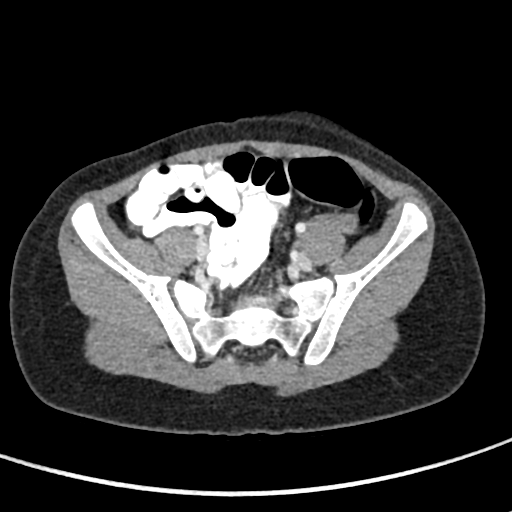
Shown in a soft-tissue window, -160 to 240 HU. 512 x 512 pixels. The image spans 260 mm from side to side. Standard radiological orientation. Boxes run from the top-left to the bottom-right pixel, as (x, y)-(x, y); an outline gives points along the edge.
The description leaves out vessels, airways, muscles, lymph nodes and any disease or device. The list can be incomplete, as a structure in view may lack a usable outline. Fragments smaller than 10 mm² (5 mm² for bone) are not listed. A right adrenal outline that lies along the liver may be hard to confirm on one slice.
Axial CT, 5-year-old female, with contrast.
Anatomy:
Small intestine: outline (243, 149) (270, 153) (284, 159) (291, 198) (289, 205) (281, 210) (263, 263) (242, 284) (225, 290) (214, 285) (205, 274) (209, 249) (207, 225) (173, 225) (149, 239) (127, 222) (125, 203) (142, 177) (155, 166) (204, 162). Large intestine: outline (304, 154) (341, 156) (365, 180) (378, 199) (373, 220) (365, 230) (345, 233) (306, 220) (315, 214) (340, 210) (313, 202) (292, 190) (287, 161). The bones are at outline (84, 204) (92, 206) (104, 235) (125, 260) (145, 274) (168, 279) (167, 290) (172, 297) (179, 281) (196, 287) (204, 283) (207, 287) (204, 307) (211, 319) (227, 318) (249, 307) (265, 308) (276, 317) (294, 319) (298, 305) (290, 295) (290, 289) (301, 282) (322, 278) (333, 280) (340, 274) (352, 273) (366, 266) (392, 237) (406, 204) (417, 207) (425, 218) (426, 226) (358, 292) (331, 348) (319, 362) (306, 361) (309, 345) (319, 325) (316, 320) (303, 332) (293, 353) (288, 352) (276, 337) (254, 345) (227, 338) (215, 352) (210, 353) (194, 337) (195, 355) (188, 360) (178, 352) (144, 295) (82, 240) (72, 218). Skin surface: outline (261, 110) (300, 112) (343, 126) (394, 155) (430, 183) (450, 206) (471, 240) (485, 293) (483, 338) (477, 359) (465, 381) (442, 401) (394, 418) (342, 429) (280, 435) (181, 435) (144, 431) (65, 413) (43, 402) (26, 382) (16, 359) (10, 333) (9, 296) (16, 251) (27, 227) (47, 198) (67, 177) (89, 164) (189, 126).